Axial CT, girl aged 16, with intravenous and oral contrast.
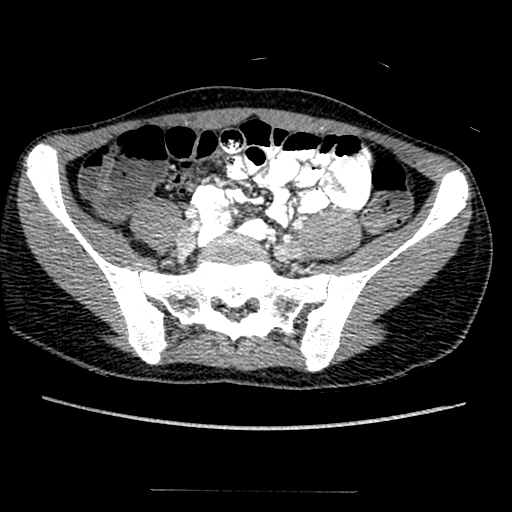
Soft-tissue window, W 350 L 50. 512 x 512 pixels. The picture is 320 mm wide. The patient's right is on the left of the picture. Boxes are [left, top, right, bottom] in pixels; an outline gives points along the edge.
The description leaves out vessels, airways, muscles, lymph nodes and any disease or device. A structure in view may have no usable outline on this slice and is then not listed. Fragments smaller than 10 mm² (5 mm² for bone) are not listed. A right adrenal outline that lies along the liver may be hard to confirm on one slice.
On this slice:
| Organ or tissue | Where |
|---|---|
| Small intestine | outline 250,118 281,128 353,134 360,138 373,151 369,194 365,203 357,210 330,204 311,214 298,212 285,229 268,217 265,222 273,233 263,240 228,233 200,247 198,211 191,197 175,192 169,182 170,173 177,169 168,152 167,130 173,125 199,130 224,129 |
| Large intestine | outline 146,123 160,124 164,128 163,138 169,162 166,177 122,223 101,219 78,192 80,166 92,150 118,134; outline 381,150 395,155 405,165 409,177 409,187 413,195 413,209 411,214 393,229 380,234 370,234 363,228 358,217 370,199 372,168 376,154 |
| Bones | outline 40,144 56,153 63,204 76,229 104,260 136,271 138,275 145,270 179,276 194,272 202,261 241,265 251,260 265,262 276,275 288,279 358,273 378,264 415,234 429,215 446,174 459,171 468,189 465,205 449,221 401,251 366,281 342,326 337,348 327,365 318,370 308,369 307,358 300,348 308,316 325,303 324,299 304,302 292,320 290,332 274,326 261,337 240,335 233,340 203,323 183,324 161,300 146,294 147,301 163,314 166,344 159,352 159,359 149,363 129,342 125,318 105,274 77,238 50,211 28,177 27,159 with a hole 212,296 220,297 230,306 238,306 253,296 259,300 260,308 236,323 211,308 |
| Skin surface | outline 203,86 293,88 329,96 409,136 447,150 468,168 487,212 493,255 479,309 457,348 430,365 383,383 355,388 281,392 226,383 185,387 122,381 58,357 14,331 1,297 1,213 14,172 28,145 47,132 106,120 169,94 |